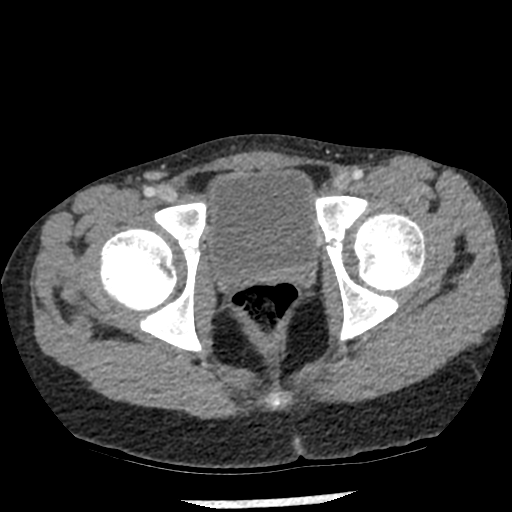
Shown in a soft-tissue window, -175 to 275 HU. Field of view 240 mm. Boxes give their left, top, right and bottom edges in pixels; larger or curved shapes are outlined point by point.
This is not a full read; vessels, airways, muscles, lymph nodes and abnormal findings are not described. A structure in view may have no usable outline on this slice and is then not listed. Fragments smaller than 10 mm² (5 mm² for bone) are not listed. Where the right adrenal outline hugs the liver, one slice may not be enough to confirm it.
Pediatric CT, axial slice, female aged 7, contrast-enhanced.
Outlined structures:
- Bladder: outline (288, 169) (304, 172) (313, 188) (318, 238) (316, 260) (306, 267) (279, 269) (230, 283) (217, 283) (210, 259) (208, 233) (211, 179) (226, 172)
- Rectum: outline (270, 281) (292, 281) (298, 285) (302, 296) (287, 328) (278, 376) (268, 372) (263, 358) (224, 305) (226, 296) (234, 288)
- Head of the right femur: outline (134, 229) (153, 232) (166, 243) (171, 251) (170, 262) (176, 274) (167, 297) (146, 310) (133, 309) (112, 298) (106, 292) (100, 274) (100, 254) (105, 242) (120, 232)
- Head of the left femur: outline (382, 213) (397, 214) (410, 220) (420, 229) (423, 237) (424, 260) (421, 270) (410, 283) (398, 289) (374, 287) (359, 275) (360, 259) (354, 249) (356, 236) (367, 219)
- Remaining bones: outline (199, 202) (205, 205) (205, 225) (198, 240) (199, 259) (193, 289) (193, 323) (201, 346) (201, 349) (195, 351) (180, 348) (144, 331) (140, 327) (140, 322) (175, 301) (182, 294) (187, 279) (187, 263) (183, 249) (178, 240) (156, 221) (154, 215) (165, 208); left=274, top=399, right=279, bottom=404; outline (327, 196) (351, 196) (367, 202) (363, 212) (344, 231) (341, 240) (342, 263) (347, 275) (355, 284) (378, 295) (388, 296) (398, 305) (393, 313) (380, 322) (360, 334) (345, 339) (340, 338) (344, 321) (340, 288) (326, 249) (326, 246) (331, 246) (335, 239) (326, 241) (317, 221) (316, 200)
- Body surface (skin): outline (243, 134) (282, 134) (410, 152) (477, 176) (494, 189) (509, 209) (510, 302) (475, 385) (451, 419) (433, 435) (400, 447) (338, 459) (302, 460) (245, 469) (187, 467) (143, 459) (81, 438) (59, 418) (39, 390) (22, 358) (1, 301) (1, 268) (25, 233) (60, 202) (100, 178) (204, 142)